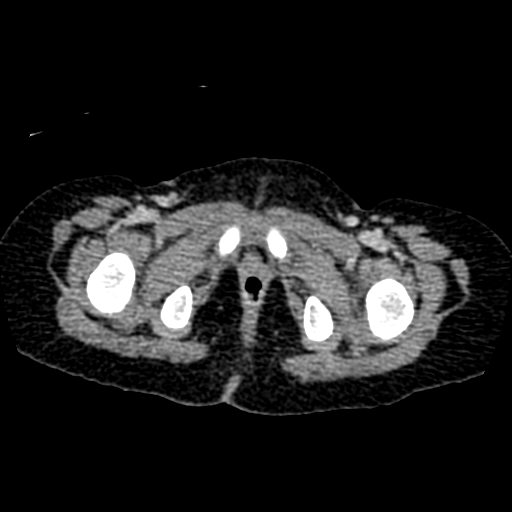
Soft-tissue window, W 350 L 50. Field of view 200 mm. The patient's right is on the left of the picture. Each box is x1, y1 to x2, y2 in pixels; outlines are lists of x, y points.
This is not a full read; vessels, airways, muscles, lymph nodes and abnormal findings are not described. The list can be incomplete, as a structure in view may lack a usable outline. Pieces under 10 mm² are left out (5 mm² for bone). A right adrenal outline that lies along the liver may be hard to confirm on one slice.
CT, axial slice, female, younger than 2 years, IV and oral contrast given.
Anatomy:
Rectum at x1=241 y1=272 x2=264 y2=305. Upper right femur at outline [114, 253, 124, 254, 128, 258, 133, 268, 134, 280, 130, 288, 129, 297, 123, 307, 118, 311, 109, 312, 99, 309, 94, 305, 88, 295, 87, 285, 90, 277, 102, 261]. Upper left femur at outline [387, 279, 394, 280, 402, 287, 411, 302, 412, 316, 409, 323, 399, 333, 384, 338, 376, 335, 370, 327, 367, 295, 377, 283]. Remaining bones at outline [182, 286, 187, 286, 191, 293, 192, 303, 187, 323, 179, 328, 168, 327, 161, 318, 161, 310, 167, 298]; x1=219 y1=227 x2=239 y2=254; x1=267 y1=229 x2=286 y2=257; outline [311, 296, 317, 298, 324, 306, 328, 311, 332, 322, 332, 332, 325, 339, 320, 341, 310, 339, 307, 336, 304, 328, 304, 310, 306, 307, 306, 302, 308, 298]. The body surface (skin) is at outline [246, 157, 280, 158, 308, 164, 354, 197, 367, 202, 405, 198, 452, 208, 480, 220, 510, 242, 511, 271, 506, 302, 510, 306, 481, 370, 466, 380, 378, 407, 301, 415, 263, 415, 219, 405, 185, 405, 109, 387, 48, 367, 20, 348, 1, 306, 5, 302, 0, 271, 0, 239, 1, 228, 28, 202, 52, 186, 77, 178, 117, 175, 152, 182].